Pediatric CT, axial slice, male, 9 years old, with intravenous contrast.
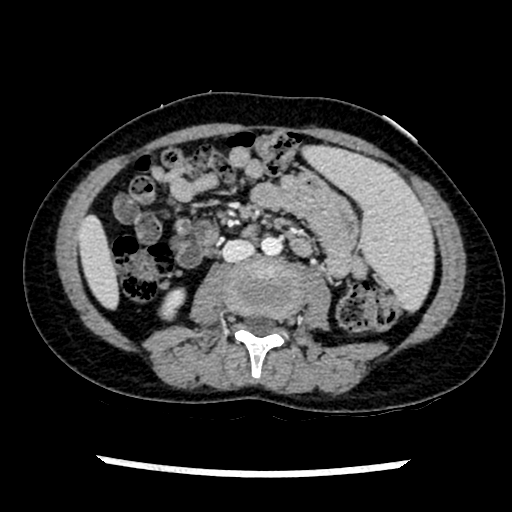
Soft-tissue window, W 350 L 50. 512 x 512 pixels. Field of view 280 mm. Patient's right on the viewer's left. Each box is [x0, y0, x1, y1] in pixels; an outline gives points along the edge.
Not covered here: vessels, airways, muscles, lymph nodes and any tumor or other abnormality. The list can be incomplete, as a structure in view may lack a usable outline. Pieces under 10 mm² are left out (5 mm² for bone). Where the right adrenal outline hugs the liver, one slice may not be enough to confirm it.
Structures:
Liver: [79, 215, 117, 309]
Spleen: outline 305,145 342,149 374,160 394,171 418,198 431,229 433,268 426,294 413,311 406,308 362,251 362,205 307,160 302,151
Small intestine: outline 199,145 215,146 223,152 248,148 258,157 264,173 271,178 280,178 290,170 309,170 319,175 359,218 356,250 367,267 366,275 346,279 331,277 327,260 320,254 310,228 287,211 251,203 247,193 258,181 246,179 241,171 217,188 194,192 187,201 176,199 164,186 160,187 154,201 142,206 158,214 160,236 150,243 142,243 130,223 122,224 115,218 114,195 124,190 134,175 148,175 156,164 169,170 179,168; [170, 217, 222, 268]; [290, 238, 311, 257]
Large intestine: outline 123,232 134,234 143,246 148,246 159,240 167,242 173,252 175,272 170,279 162,279 159,282 159,295 149,303 139,304 132,301 123,293 119,285 109,243 113,237; [131, 152, 153, 173]; [160, 146, 183, 168]; outline 277,128 290,129 302,134 299,147 283,172 277,177 265,171 259,154 253,148 246,146 227,148 223,141 225,136 239,130 250,130 269,135; outline 368,279 374,281 387,292 394,294 403,307 403,314 387,331 347,333 335,321 336,305 342,295 349,289 353,280
Right kidney: [158, 287, 185, 320]
Skeleton: outline 241,329 259,338 272,334 277,334 283,340 283,342 280,345 271,347 265,353 261,363 261,369 258,377 254,377 252,375 252,363 247,346 242,341 236,339 235,333
Outer skin contour: outline 211,91 342,100 386,116 417,140 474,209 493,242 501,265 505,284 503,317 495,344 476,373 445,395 404,409 333,415 257,400 184,404 136,399 88,381 54,354 30,316 23,283 26,239 41,202 76,160 121,125 168,102